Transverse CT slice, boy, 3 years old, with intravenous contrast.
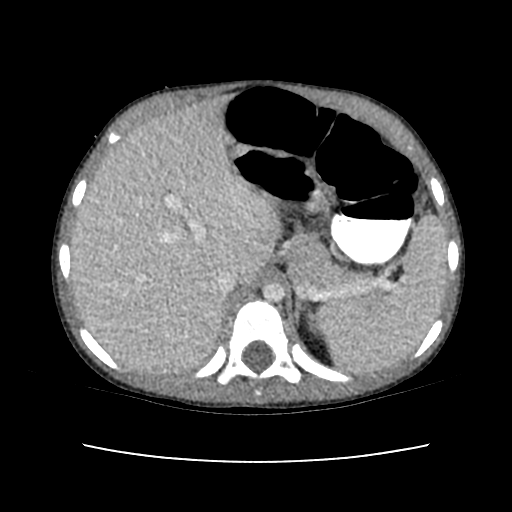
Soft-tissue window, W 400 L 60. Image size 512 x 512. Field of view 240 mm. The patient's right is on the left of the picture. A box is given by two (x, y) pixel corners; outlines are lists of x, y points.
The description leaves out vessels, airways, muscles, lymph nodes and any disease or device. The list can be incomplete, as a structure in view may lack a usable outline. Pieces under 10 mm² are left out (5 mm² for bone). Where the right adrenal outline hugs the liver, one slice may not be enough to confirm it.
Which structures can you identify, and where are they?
Liver: outline (226, 94) (229, 98) (223, 109) (223, 122) (227, 165) (238, 180) (276, 209) (281, 218) (281, 234) (262, 269) (229, 293) (221, 315) (217, 342) (205, 363) (173, 376) (137, 373) (120, 366) (109, 355) (80, 315) (70, 263) (74, 224) (93, 172) (124, 135) (158, 114). Large intestine: outline (257, 84) (282, 86) (323, 103) (359, 112) (381, 124) (409, 149) (419, 171) (419, 199) (405, 243) (394, 258) (379, 265) (363, 265) (342, 253) (328, 231) (326, 190) (303, 155) (230, 139) (226, 123) (227, 104) (242, 89). Stomach at outline (234, 146) (262, 148) (305, 160) (321, 191) (323, 206) (320, 213) (312, 217) (293, 213) (253, 190) (238, 176) (232, 166) (229, 152). Spinal canal at (242, 340)-(274, 370). Pancreas: outline (302, 235) (312, 235) (319, 238) (334, 261) (343, 268) (351, 271) (372, 271) (373, 273) (360, 281) (334, 288) (312, 290) (300, 287) (289, 277) (285, 263) (285, 253) (290, 243). Left adrenal gland: (294, 299)-(311, 327). The left kidney is at (305, 311)-(317, 335). The spleen is at outline (427, 214) (438, 218) (447, 240) (445, 292) (432, 325) (417, 346) (402, 359) (364, 374) (340, 371) (326, 346) (319, 309) (338, 300) (369, 304) (394, 290) (402, 276) (406, 250) (420, 221). Skeleton: (59, 245)-(70, 277); (72, 180)-(86, 205); outline (84, 329) (109, 355) (116, 365) (116, 367) (111, 367) (103, 362) (85, 344) (80, 334) (80, 331); (109, 133)-(119, 143); (196, 346)-(225, 377); outline (256, 301) (267, 302) (279, 314) (283, 333) (287, 339) (287, 353) (291, 363) (300, 374) (298, 381) (288, 381) (278, 374) (260, 377) (275, 360) (273, 349) (262, 339) (254, 339) (249, 342) (243, 348) (240, 357) (243, 363) (256, 375) (255, 377) (237, 373) (225, 383) (218, 381) (229, 361) (229, 343) (237, 314) (247, 303); outline (295, 344) (297, 344) (315, 362) (331, 370) (343, 374) (348, 379) (346, 381) (333, 381) (319, 377) (307, 371) (293, 358) (291, 351) (292, 347); outline (438, 320) (441, 322) (442, 325) (437, 337) (422, 353) (417, 356) (415, 354) (419, 349) (424, 338) (432, 327) (432, 325); (430, 178)-(444, 205); (448, 241)-(458, 270). Outer skin contour at outline (254, 78) (348, 90) (384, 104) (416, 132) (448, 185) (464, 245) (464, 277) (459, 306) (453, 325) (432, 360) (414, 376) (390, 389) (342, 403) (290, 409) (193, 406) (141, 395) (110, 383) (82, 359) (62, 325) (52, 287) (54, 231) (68, 184) (99, 132) (126, 105) (157, 90).